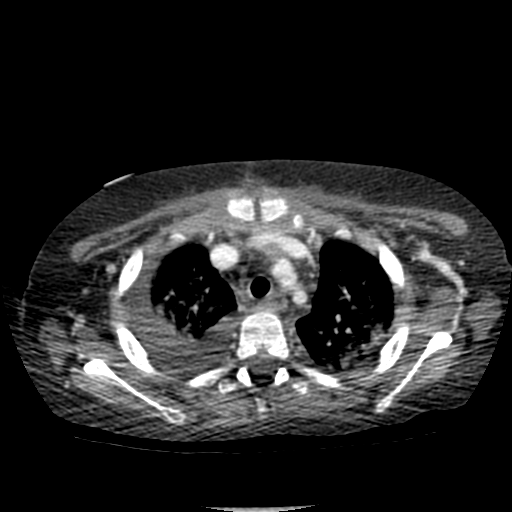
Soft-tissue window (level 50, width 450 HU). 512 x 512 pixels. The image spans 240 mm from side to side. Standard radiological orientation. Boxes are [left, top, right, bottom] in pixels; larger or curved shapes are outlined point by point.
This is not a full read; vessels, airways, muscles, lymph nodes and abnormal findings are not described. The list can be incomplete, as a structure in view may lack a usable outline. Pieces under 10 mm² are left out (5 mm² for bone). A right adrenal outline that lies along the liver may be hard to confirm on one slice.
Axial CT image, 4 y, boy, IV contrast given.
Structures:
Vertebral canal: [250, 353, 275, 377]. Right lung: outline 191,243 198,244 207,251 210,263 228,283 236,303 232,311 200,335 178,327 164,307 154,303 151,298 152,283 162,260 175,249; area 11.2 cm². Left lung: outline 329,237 352,241 374,255 387,274 396,299 391,325 373,337 369,357 341,371 327,371 314,366 296,335 294,325 307,305 314,285 317,253; area 20.9 cm². Esophagus at [258, 294, 287, 311]. Bone at outline 93,359 102,360 116,376 137,392 154,401 160,406 164,408 178,408 185,416 183,421 179,424 176,424 165,420 161,415 162,411 160,409 147,402 140,396 133,393 122,385 113,383 113,380 111,378 104,380 97,376 89,377 85,373 84,367 88,362; outline 138,250 141,253 141,266 139,271 131,283 120,293 117,293 120,286 120,276 122,271 128,261; outline 119,324 131,333 144,350 145,358 151,367 150,372 147,373 139,369 129,360 124,353 117,332; [174, 234, 183, 238]; [192, 364, 231, 386]; [218, 380, 234, 395]; [228, 199, 253, 220]; [238, 312, 287, 357]; [238, 368, 249, 384]; [255, 398, 265, 411]; [262, 199, 286, 219]; [275, 368, 287, 383]; [294, 216, 301, 227]; [294, 383, 307, 394]; [297, 366, 336, 387]; [336, 227, 349, 238]; outline 436,332 446,332 451,337 451,341 449,344 446,347 438,349 425,357 405,384 390,397 388,405 382,411 377,411 376,410 378,404 387,396 390,395 400,385 419,360 426,349 427,344 433,337 434,333; outline 400,325 404,325 407,328 407,336 405,343 401,349 399,356 393,364 386,370 379,372 377,371 377,369 381,363 382,349 398,331; outline 379,245 385,246 399,262 403,273 403,283 401,285 392,279 380,262 380,251 378,248. The body surface (skin) is at outline 256,159 328,160 400,168 446,184 481,211 510,253 510,301 487,363 467,397 448,409 347,435 277,435 197,443 119,435 77,424 59,415 45,400 24,363 5,305 6,295 25,281 53,229 85,199 122,176 182,165.